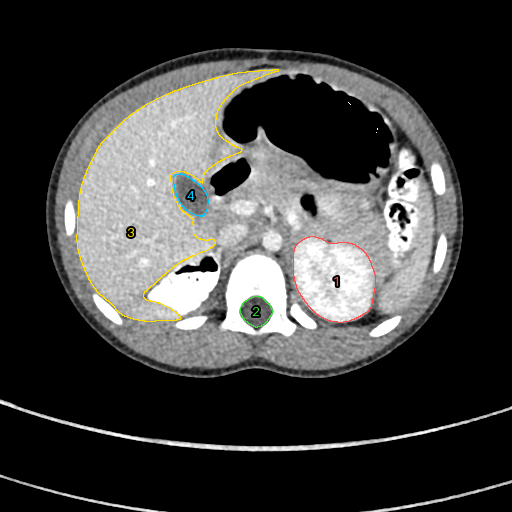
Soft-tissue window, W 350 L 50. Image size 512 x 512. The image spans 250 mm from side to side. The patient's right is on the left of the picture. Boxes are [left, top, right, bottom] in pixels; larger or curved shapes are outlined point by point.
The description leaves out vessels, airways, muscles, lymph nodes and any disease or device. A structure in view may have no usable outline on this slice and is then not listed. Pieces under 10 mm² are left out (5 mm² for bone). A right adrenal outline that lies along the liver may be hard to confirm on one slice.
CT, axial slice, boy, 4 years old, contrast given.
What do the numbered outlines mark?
1: left kidney
2: spinal canal
3: liver
4: gallbladder
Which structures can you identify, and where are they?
Spinal canal: [240, 296, 272, 327]
Liver: outline 272,69 278,71 238,86 217,111 215,126 218,133 241,151 210,167 204,173 202,183 183,171 176,171 170,176 177,204 193,219 193,233 198,238 215,241 209,249 175,265 143,294 147,300 171,308 181,318 144,321 122,315 93,287 77,249 79,193 96,149 125,118 156,98 219,76
Gallbladder: [173, 173, 208, 216]
Spleen: outline 422,178 425,180 430,193 433,214 433,236 427,270 410,306 401,313 386,313 378,309 377,299 386,283 412,263 412,246 419,223 418,193
Stomach: outline 285,71 304,71 325,80 363,98 388,117 395,132 396,158 392,171 377,188 360,191 341,187 318,177 294,157 261,140 240,146 220,132 218,114 236,90
Pancreas: outline 260,158 274,160 294,177 295,192 286,210 281,210 268,202 257,202 246,198 228,198 230,193 245,187 252,180 255,175 254,165; outline 371,214 378,214 381,217 387,235 385,245 392,258 392,266 390,272 386,276 381,276 375,271 368,253 358,244 347,240 331,241 325,236 327,233 343,230 360,218
Duodenum: outline 238,154 246,154 249,157 253,175 245,185 229,191 226,195 231,220 221,225 213,237 202,237 196,233 195,222 197,218 204,218 209,209 210,199 205,184 205,176 216,165
Small intestine: outline 300,179 326,183 351,192 371,194 374,199 374,210 360,216 341,229 325,232 317,231 305,222 296,205 297,181
Large intestine: outline 205,252 211,252 217,258 219,276 211,292 197,308 181,314 160,301 145,297 145,294 174,268; outline 403,146 413,150 415,154 414,164 423,170 416,194 417,225 411,243 411,261 407,265 395,267 392,252 387,245 388,231 384,218 384,207 388,199 390,178 396,169 399,151
Left kidney: outline 309,236 331,243 352,243 366,253 375,274 372,303 367,312 349,321 337,322 319,316 307,305 294,281 293,251 299,241
Bones: [64, 202, 75, 235]; [93, 294, 121, 324]; [176, 316, 205, 329]; outline 256,254 270,258 281,270 286,296 285,316 295,325 295,329 289,335 278,331 259,332 269,321 273,308 263,296 258,294 245,299 238,311 240,317 255,333 234,331 222,327 227,314 226,292 232,271 241,260; [290, 304, 316, 328]; [370, 316, 400, 336]; [431, 164, 445, 194]; [434, 235, 446, 271]
Skin surface: outline 217,48 318,52 369,68 398,84 415,99 449,151 459,180 463,208 461,246 455,270 443,297 423,325 398,347 368,365 326,378 296,377 259,369 216,377 163,373 128,357 104,340 78,312 58,277 48,243 46,197 54,163 73,127 99,99 132,76 179,56